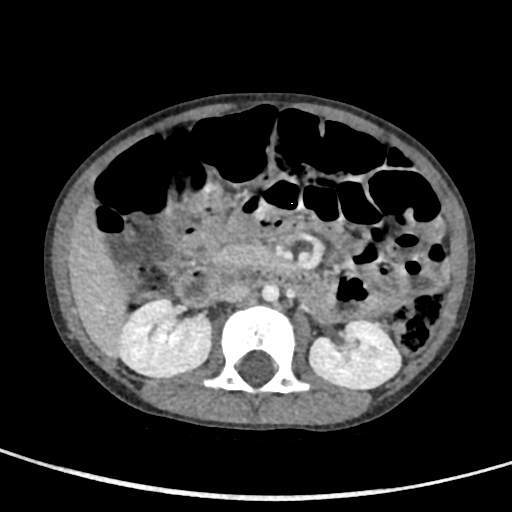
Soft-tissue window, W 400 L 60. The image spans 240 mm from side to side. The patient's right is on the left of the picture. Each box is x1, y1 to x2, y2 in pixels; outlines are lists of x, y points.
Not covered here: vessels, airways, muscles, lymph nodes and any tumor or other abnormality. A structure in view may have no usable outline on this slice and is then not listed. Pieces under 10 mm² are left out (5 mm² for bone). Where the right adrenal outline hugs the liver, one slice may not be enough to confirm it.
Transverse CT slice, male aged 4, contrast given.
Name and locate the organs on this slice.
[{"structure": "spinal canal", "location": ["outline [251, 351, 265, 352, 271, 357, 273, 361, 274, 366, 271, 375, 261, 382, 250, 381, 246, 379, 240, 372, 240, 361, 247, 353]"]},
{"structure": "liver", "location": ["outline [87, 194, 91, 198, 95, 232, 126, 295, 126, 313, 117, 335, 115, 358, 102, 351, 89, 336, 72, 289, 70, 238, 78, 210]"]},
{"structure": "pancreas", "location": ["outline [231, 245, 265, 246, 280, 258, 280, 262, 219, 262, 216, 259, 217, 253, 222, 248]"]},
{"structure": "duodenum", "location": ["outline [252, 263, 286, 266, 300, 270, 307, 274, 307, 280, 300, 288, 284, 288, 276, 283, 260, 286, 233, 284, 223, 289, 212, 301, 198, 306, 187, 305, 178, 295, 178, 281, 192, 268, 205, 264]"]},
{"structure": "small intestine", "location": ["outline [380, 167, 418, 170, 431, 182, 441, 201, 445, 231, 440, 241, 450, 264, 447, 284, 414, 293, 380, 317, 323, 324, 309, 315, 298, 294, 313, 272, 326, 268, 325, 261, 332, 250, 330, 242, 314, 231, 291, 229, 224, 244, 205, 262, 197, 262, 182, 242, 181, 232, 186, 225, 219, 225, 245, 197, 258, 193, 278, 179, 300, 180, 313, 176, 358, 179]"]},
{"structure": "large intestine", "location": ["outline [261, 102, 302, 108, 353, 126, 399, 147, 415, 166, 381, 165, 359, 177, 280, 176, 260, 186, 225, 183, 224, 217, 211, 223, 190, 216, 179, 230, 179, 241, 190, 253, 191, 265, 177, 279, 175, 296, 131, 303, 96, 230, 92, 200, 96, 175, 118, 152, 143, 136, 189, 128, 197, 119, 241, 110]", "outline [438, 289, 444, 290, 446, 297, 435, 331, 422, 351, 411, 357, 405, 356, 399, 350, 386, 318, 398, 304, 417, 294]"]},
{"structure": "right kidney", "location": ["outline [155, 300, 169, 301, 177, 320, 203, 316, 209, 321, 211, 344, 201, 364, 175, 375, 154, 377, 135, 371, 121, 359, 118, 339, 124, 324, 137, 309]"]},
{"structure": "left kidney", "location": ["outline [355, 321, 370, 322, 381, 328, 397, 349, 401, 362, 392, 376, 368, 389, 351, 389, 332, 383, 315, 372, 309, 362, 310, 348, 320, 337, 326, 337, 337, 345, 357, 344, 360, 341, 356, 337, 348, 336, 344, 332, 344, 327]"]},
{"structure": "bones", "location": ["outline [254, 306, 276, 310, 287, 319, 294, 341, 290, 369, 298, 382, 309, 385, 306, 390, 286, 393, 262, 391, 260, 389, 276, 374, 279, 366, 266, 351, 257, 348, 247, 351, 233, 365, 238, 375, 253, 391, 204, 384, 205, 380, 217, 378, 226, 364, 221, 343, 224, 326, 237, 312]"]},
{"structure": "skin surface", "location": ["outline [221, 94, 312, 96, 348, 104, 373, 114, 420, 143, 444, 169, 465, 204, 473, 232, 475, 270, 469, 308, 461, 331, 435, 370, 403, 401, 371, 421, 321, 432, 235, 431, 157, 417, 128, 405, 102, 386, 72, 355, 55, 327, 46, 296, 43, 251, 50, 213, 68, 179, 95, 150, 132, 124, 175, 104]"]}]